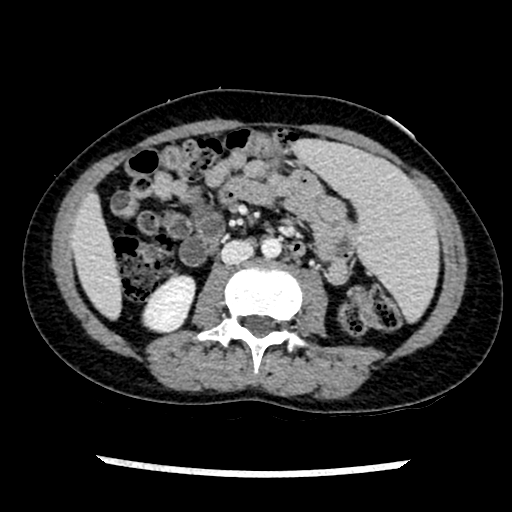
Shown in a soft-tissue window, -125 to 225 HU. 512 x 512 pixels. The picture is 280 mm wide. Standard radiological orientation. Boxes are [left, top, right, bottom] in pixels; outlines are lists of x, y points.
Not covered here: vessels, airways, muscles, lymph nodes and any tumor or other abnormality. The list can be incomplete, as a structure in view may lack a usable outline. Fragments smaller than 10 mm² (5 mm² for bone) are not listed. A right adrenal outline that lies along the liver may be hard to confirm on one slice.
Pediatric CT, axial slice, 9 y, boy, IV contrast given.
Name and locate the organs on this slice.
The liver is at outline 89,192 95,192 98,196 101,216 113,256 120,293 120,311 115,319 110,319 101,312 90,299 74,259 72,249 74,222. The spleen is at outline 304,139 354,147 390,162 410,179 426,201 437,231 438,263 430,299 414,323 407,321 390,293 360,259 357,251 358,210 355,205 310,168 295,151 294,145. Small intestine at outline 234,150 273,167 309,170 320,178 328,191 343,200 355,223 355,253 350,264 351,275 346,281 338,284 327,281 326,266 316,253 309,226 287,213 240,201 237,210 226,219 220,243 213,255 203,264 191,267 180,259 179,240 159,232 146,234 136,221 118,217 110,210 109,201 114,191 126,189 133,178 149,177 159,171 173,174 205,152 221,157; [287, 240, 306, 259]. Large intestine at outline 132,226 145,236 166,236 173,242 176,251 172,270 150,296 139,303 129,300 122,293 112,248 114,235 121,229; outline 244,127 265,131 291,129 302,135 292,143 292,155 279,165 273,165 262,158 234,148 219,154 205,149 173,171 161,168 149,175 133,176 125,169 126,158 143,148 161,149 170,144 180,145 186,138 218,136; outline 361,281 376,282 395,303 402,317 400,328 393,332 369,329 359,337 349,335 343,330 339,308 346,298 350,287. Right kidney: outline 180,274 190,276 195,282 193,297 183,321 177,328 168,332 159,332 147,328 144,325 142,316 146,303 159,288. Skeleton at outline 249,269 285,274 294,281 301,294 299,308 287,319 258,313 239,315 236,318 242,327 257,338 263,338 272,332 285,331 295,335 301,342 291,345 289,340 285,339 269,345 263,351 256,368 252,350 242,339 230,338 226,343 222,343 217,339 199,337 201,333 219,326 231,317 226,303 226,287 235,274. The outer skin contour is at outline 222,88 330,96 365,106 403,125 448,172 489,234 499,263 503,292 495,339 483,361 466,379 435,399 396,411 365,415 306,413 255,401 173,405 139,400 106,389 76,372 49,347 31,317 22,278 26,233 46,189 86,147 124,120 180,96.